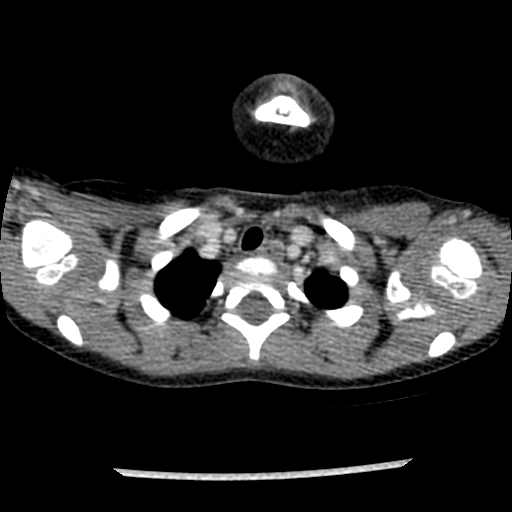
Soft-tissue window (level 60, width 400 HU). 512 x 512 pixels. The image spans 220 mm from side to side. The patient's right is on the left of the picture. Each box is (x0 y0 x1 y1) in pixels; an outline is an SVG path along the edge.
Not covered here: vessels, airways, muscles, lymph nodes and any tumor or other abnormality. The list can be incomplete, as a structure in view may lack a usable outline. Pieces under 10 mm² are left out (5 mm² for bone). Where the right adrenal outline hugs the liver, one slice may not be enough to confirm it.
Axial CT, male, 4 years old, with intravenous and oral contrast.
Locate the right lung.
Outline M187 250H192L202 259L216 262L220 269L215 283L200 310L192 317L183 318L174 314L160 301L155 291V281L161 270Z.
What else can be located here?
Vertebral canal: (238 292 271 325)
Esophagus: (259 239 284 260)
Left lung: (306 271 346 307)
Bone: (22 220 76 285); (58 315 82 344); (99 260 118 290); (140 294 169 324); (152 251 172 271); outline M187 208L197 209L199 215L187 225L168 236L167 238L161 239L159 237L160 226L165 218L178 210Z; (212 281 223 295); outline M281 312L287 314L289 316L288 319L270 332L262 342L257 359H253L250 357L249 344L243 334L222 319L223 314L230 313L238 316L250 325L258 326L267 321L273 314Z; outline M250 282H259L268 285L276 290L284 301L283 307L281 309L274 307L269 300L257 289H251L241 298L234 307H226V299L230 290L240 283L245 284Z; (237 258 275 275); (255 95 309 126); (287 282 307 301); outline M324 219L335 220L344 225L352 233L354 237V243L351 249L343 248L327 232L322 221Z; (327 305 362 326); (340 266 358 286); (387 271 410 303); (398 304 434 319); (429 332 454 356); (431 238 481 298)
Body surface (skin): outline M25 169L38 170L62 180L110 179L156 188L229 187L294 191L394 184L467 202L510 220V305L496 337L480 353L441 371L380 387L314 390L262 382H235L161 388L123 381L74 363L32 340L14 325L1 304V206L14 178Z; outline M275 72L306 78L322 91L333 109L334 128L329 143L318 155L306 161L276 163L261 159L244 147L234 130L232 107L239 92L254 79Z